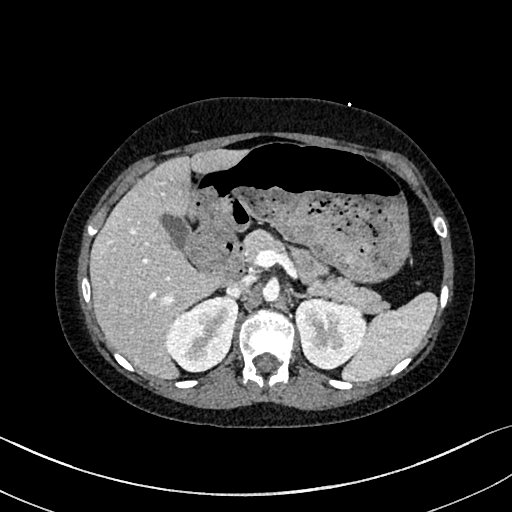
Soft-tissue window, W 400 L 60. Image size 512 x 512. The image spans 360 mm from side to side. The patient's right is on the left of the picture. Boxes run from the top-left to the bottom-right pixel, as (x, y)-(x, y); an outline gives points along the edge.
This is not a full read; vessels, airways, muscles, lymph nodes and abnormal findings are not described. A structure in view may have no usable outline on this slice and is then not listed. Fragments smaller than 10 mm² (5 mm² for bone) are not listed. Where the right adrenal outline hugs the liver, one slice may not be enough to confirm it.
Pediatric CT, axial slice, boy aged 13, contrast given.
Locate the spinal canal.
Outline (264, 353) (273, 355) (278, 361) (278, 365) (276, 368) (269, 372) (260, 371) (255, 366) (254, 363) (254, 359) (257, 356).
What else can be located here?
- Liver: outline (218, 148) (246, 151) (227, 167) (202, 172) (191, 169) (185, 213) (166, 208) (157, 216) (158, 226) (169, 243) (196, 271) (218, 275) (222, 279) (216, 289) (186, 307) (169, 324) (163, 346) (178, 376) (164, 378) (139, 367) (115, 348) (104, 334) (96, 316) (91, 286) (92, 245) (114, 207) (150, 171) (170, 158) (190, 158) (198, 152); 82.0 cm²
- Gallbladder: outline (165, 210) (169, 210) (179, 215) (189, 226) (189, 237) (182, 251) (179, 251) (174, 247) (160, 227) (159, 216); 4.2 cm²
- Spleen: outline (423, 292) (435, 295) (437, 304) (431, 323) (417, 346) (380, 375) (366, 380) (344, 380) (342, 371) (363, 346) (366, 330) (372, 319) (386, 310) (399, 309); 20.9 cm²
- Stomach: outline (284, 141) (363, 154) (397, 180) (405, 197) (410, 245) (404, 264) (394, 275) (376, 283) (354, 281) (301, 243) (285, 239) (269, 223) (253, 216) (249, 218) (248, 228) (241, 233) (223, 219) (197, 222) (188, 217) (192, 190) (206, 173) (230, 168) (256, 146); 98.6 cm²
- Pancreas: outline (260, 228) (281, 241) (284, 244) (287, 252) (276, 252) (269, 248) (263, 248) (255, 255) (251, 264) (248, 264) (245, 260) (246, 248) (243, 241) (249, 233); outline (320, 277) (324, 280) (334, 277) (342, 277) (350, 280) (356, 286) (367, 287) (377, 293) (383, 301) (387, 301) (389, 307) (376, 313) (367, 313) (350, 303) (338, 301) (325, 295) (310, 295) (307, 292) (308, 287); 12.0 cm²
- Duodenum: outline (211, 221) (224, 221) (244, 248) (245, 271) (237, 279) (229, 278) (224, 274) (199, 271) (186, 253) (188, 242) (196, 228) (202, 223); 12.8 cm²
- Small intestine: outline (286, 243) (297, 248) (305, 249) (314, 257) (326, 263) (329, 268) (328, 274) (326, 276) (319, 275) (308, 285) (304, 284) (299, 277); 4.6 cm²
- Right kidney: outline (215, 297) (228, 297) (237, 304) (229, 350) (215, 365) (204, 371) (193, 373) (182, 367) (169, 354) (166, 349) (166, 336) (181, 314); 19.4 cm²
- Left kidney: outline (309, 299) (349, 305) (361, 312) (365, 323) (362, 345) (336, 367) (330, 369) (319, 367) (304, 354) (295, 314) (300, 304); 18.9 cm²
- Bones: (82, 279)-(89, 301); (88, 226)-(96, 234); (115, 354)-(132, 370); (176, 380)-(196, 388); outline (261, 310) (280, 314) (285, 318) (293, 328) (293, 341) (287, 365) (287, 380) (285, 382) (277, 381) (271, 385) (269, 383) (270, 378) (277, 373) (283, 363) (274, 354) (265, 351) (252, 358) (255, 374) (261, 378) (263, 383) (260, 386) (257, 382) (250, 379) (244, 382) (243, 371) (245, 364) (240, 347) (240, 332) (246, 320); (330, 380)-(351, 389); (392, 358)-(409, 373); (434, 218)-(446, 236); (440, 287)-(447, 306)
- Skin surface: outline (226, 96) (313, 98) (371, 112) (404, 132) (424, 152) (451, 189) (471, 234) (475, 258) (473, 295) (465, 329) (453, 355) (443, 370) (414, 394) (375, 413) (338, 423) (260, 428) (200, 425) (161, 417) (128, 403) (105, 387) (70, 348) (58, 317) (54, 274) (62, 231) (78, 197) (118, 147) (142, 125) (179, 106)